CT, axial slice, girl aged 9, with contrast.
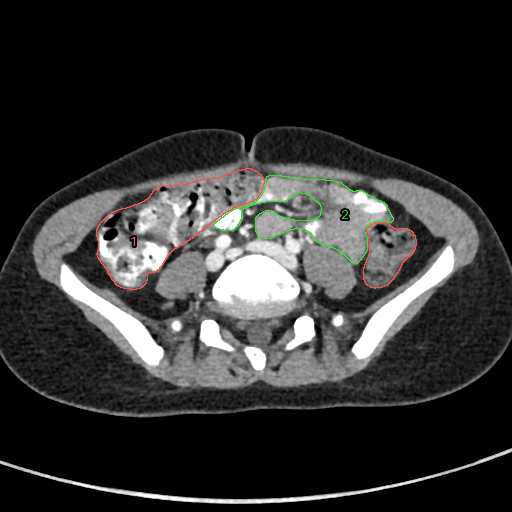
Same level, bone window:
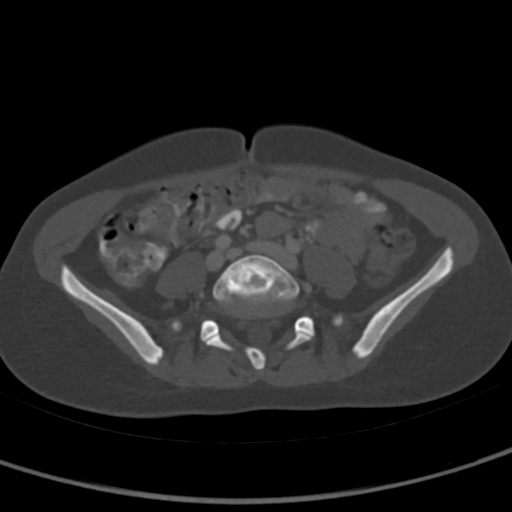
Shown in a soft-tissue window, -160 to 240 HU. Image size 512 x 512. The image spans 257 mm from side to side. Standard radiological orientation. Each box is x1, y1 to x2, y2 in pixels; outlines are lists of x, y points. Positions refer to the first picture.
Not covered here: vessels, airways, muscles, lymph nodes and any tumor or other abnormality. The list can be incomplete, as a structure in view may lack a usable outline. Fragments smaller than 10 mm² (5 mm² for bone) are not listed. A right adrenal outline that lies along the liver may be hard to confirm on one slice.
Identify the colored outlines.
1: large intestine
2: small intestine
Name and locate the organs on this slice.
- Small intestine: outline [268, 175, 341, 182, 353, 191, 362, 190, 384, 202, 393, 220, 377, 220, 364, 229, 367, 250, 357, 263, 351, 262, 338, 250, 317, 242, 301, 228, 270, 238, 257, 235, 255, 217, 265, 210, 295, 220, 317, 217, 321, 207, 305, 193, 297, 192, 285, 201, 266, 201, 244, 208, 239, 223, 232, 230, 213, 226, 229, 211, 254, 202, 261, 195]
- Large intestine: outline [245, 168, 257, 171, 264, 179, 256, 199, 227, 211, 175, 248, 159, 269, 147, 274, 142, 287, 130, 289, 114, 283, 96, 254, 96, 229, 108, 214, 143, 201, 157, 186, 217, 178]; outline [375, 222, 386, 222, 397, 229, 407, 228, 411, 230, 415, 235, 416, 245, 412, 254, 402, 263, 394, 278, 387, 285, 374, 288, 365, 283, 363, 267, 369, 253, 369, 238, 366, 228]
- Bones: outline [63, 265, 89, 290, 135, 318, 146, 329, 154, 342, 163, 351, 163, 355, 156, 365, 147, 363, 106, 317, 86, 303, 74, 298, 62, 287, 60, 274]; outline [207, 319, 213, 320, 217, 324, 221, 339, 232, 348, 231, 350, 207, 345, 202, 341, 200, 338, 201, 324, 204, 320]; outline [250, 255, 267, 256, 283, 267, 299, 287, 296, 296, 289, 300, 266, 300, 258, 301, 255, 304, 234, 294, 231, 295, 231, 303, 216, 299, 212, 290, 221, 274, 232, 262]; x1=245 y1=347 x2=265 y2=370; outline [306, 315, 313, 321, 314, 334, 309, 340, 304, 341, 288, 349, 286, 347, 287, 345, 295, 337, 294, 324, 296, 320]; outline [448, 246, 452, 249, 454, 260, 451, 271, 437, 283, 416, 296, 392, 322, 372, 352, 364, 358, 358, 358, 352, 349, 373, 315, 425, 274]
- Skin surface: outline [284, 125, 334, 132, 414, 164, 457, 186, 482, 209, 510, 252, 511, 261, 510, 349, 483, 375, 457, 391, 408, 405, 126, 417, 88, 411, 49, 399, 23, 383, 1, 363, 1, 259, 27, 218, 47, 197, 107, 162, 168, 134, 196, 128, 223, 128, 249, 135]